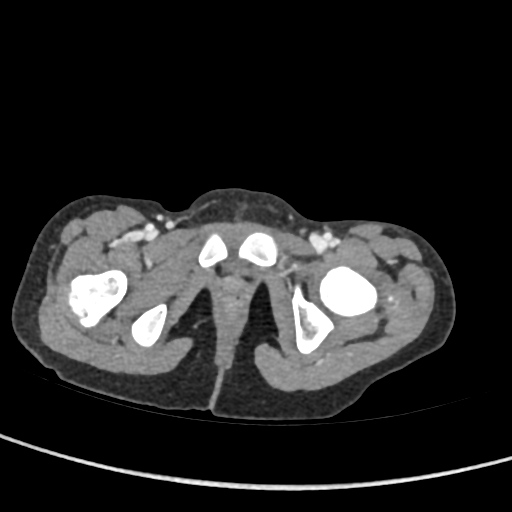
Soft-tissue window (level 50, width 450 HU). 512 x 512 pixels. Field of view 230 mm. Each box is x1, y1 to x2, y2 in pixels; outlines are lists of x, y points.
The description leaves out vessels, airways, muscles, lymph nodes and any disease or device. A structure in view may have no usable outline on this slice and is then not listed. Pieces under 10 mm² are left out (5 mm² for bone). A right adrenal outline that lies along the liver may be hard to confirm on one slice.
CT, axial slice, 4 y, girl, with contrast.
Anatomy:
Right proximal femur: x1=69 y1=269 x2=127 y2=326
Left proximal femur: x1=320 y1=266 x2=377 y2=315; x1=387 y1=294 x2=399 y2=307
Other bones: x1=131 y1=304 x2=166 y2=346; x1=198 y1=234 x2=227 y2=267; x1=239 y1=232 x2=276 y2=266; outline [296, 287, 299, 288, 302, 297, 306, 301, 311, 302, 333, 324, 333, 328, 328, 332, 318, 346, 306, 354, 302, 353, 298, 349, 296, 343, 295, 321, 292, 307, 292, 298]
Outer skin contour: outline [228, 188, 271, 194, 301, 213, 320, 220, 387, 222, 419, 235, 443, 262, 453, 289, 453, 323, 444, 341, 427, 355, 376, 382, 341, 412, 322, 419, 301, 421, 231, 419, 113, 399, 64, 381, 39, 363, 23, 346, 12, 322, 16, 291, 38, 235, 59, 210, 75, 200, 94, 195, 137, 198, 180, 207, 208, 192]